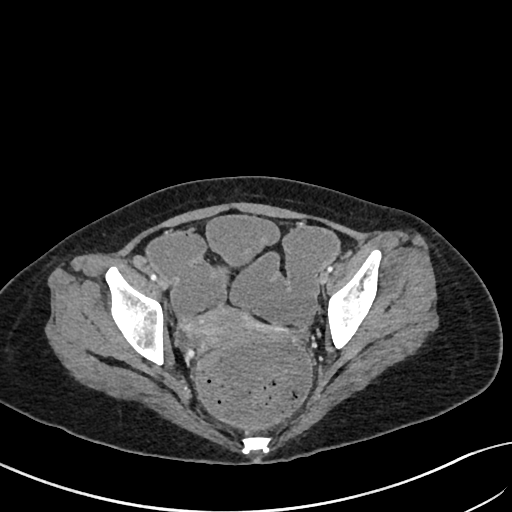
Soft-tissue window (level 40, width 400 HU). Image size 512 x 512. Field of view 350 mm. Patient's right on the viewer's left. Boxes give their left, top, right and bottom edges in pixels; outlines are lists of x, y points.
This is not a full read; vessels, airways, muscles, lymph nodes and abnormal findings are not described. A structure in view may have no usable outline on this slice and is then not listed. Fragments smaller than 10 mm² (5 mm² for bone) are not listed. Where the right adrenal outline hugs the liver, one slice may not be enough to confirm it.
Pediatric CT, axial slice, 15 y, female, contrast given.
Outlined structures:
- Large intestine: outline (234, 214) (265, 218) (274, 223) (279, 230) (279, 240) (260, 253) (277, 252) (279, 268) (284, 274) (285, 254) (281, 242) (282, 236) (291, 228) (312, 225) (337, 235) (339, 254) (319, 273) (318, 306) (310, 324) (275, 325) (230, 303) (213, 305) (195, 316) (175, 318) (170, 285) (149, 263) (146, 246) (155, 238) (182, 230) (197, 232) (203, 238) (209, 220)
- Gonad (ovary): left=175, top=327, right=199, bottom=350
- Uterus and cervix: outline (217, 306) (236, 308) (260, 323) (277, 326) (285, 331) (253, 341) (202, 346) (198, 335) (194, 331) (178, 324) (180, 318) (195, 319)
- Rectum: outline (287, 332) (305, 348) (311, 361) (311, 386) (303, 403) (285, 419) (260, 429) (235, 427) (210, 413) (194, 385) (193, 367) (198, 356) (210, 348) (257, 342)
- Bones: outline (113, 266) (117, 268) (130, 286) (155, 300) (161, 307) (163, 316) (163, 362) (161, 364) (157, 364) (139, 353) (125, 338) (112, 316) (111, 292) (105, 276) (106, 272); left=243, top=438, right=269, bottom=453; outline (374, 250) (378, 250) (380, 253) (375, 296) (353, 335) (343, 346) (338, 348) (333, 342) (329, 327) (328, 304) (330, 298) (355, 275)
- Skin surface: outline (232, 176) (269, 176) (322, 186) (402, 210) (436, 230) (477, 273) (497, 310) (503, 349) (499, 367) (489, 385) (465, 403) (432, 419) (307, 457) (267, 465) (192, 463) (129, 453) (82, 439) (0, 404) (1, 286) (75, 231) (139, 198) (185, 182)